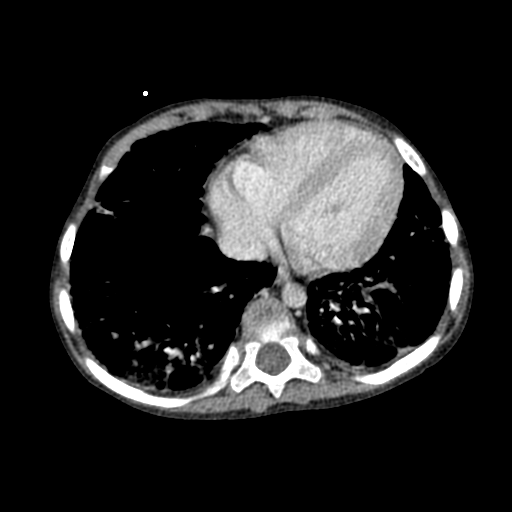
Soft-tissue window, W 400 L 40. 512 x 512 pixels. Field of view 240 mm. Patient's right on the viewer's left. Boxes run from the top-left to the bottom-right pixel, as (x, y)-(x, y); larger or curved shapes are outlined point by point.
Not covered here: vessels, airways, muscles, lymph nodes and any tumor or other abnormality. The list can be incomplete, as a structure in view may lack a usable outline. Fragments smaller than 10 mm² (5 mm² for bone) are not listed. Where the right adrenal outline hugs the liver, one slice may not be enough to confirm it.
Axial CT, male aged 4, with intravenous and oral contrast.
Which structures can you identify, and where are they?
[{"structure": "right lung", "location": ["outline (191, 124) (256, 126) (254, 132) (232, 143) (211, 162) (197, 197) (202, 221) (195, 237) (211, 240) (229, 260) (268, 264) (275, 274) (269, 284) (252, 288) (233, 327) (231, 340) (202, 380) (193, 387) (173, 390) (116, 375) (107, 368) (101, 360) (102, 352) (89, 345) (84, 334) (90, 327) (104, 324) (108, 330) (106, 337) (114, 340) (118, 336) (118, 317) (115, 314) (93, 317) (92, 314) (100, 311) (98, 307) (83, 312) (77, 308) (70, 271) (74, 243) (88, 214) (93, 212) (109, 216) (112, 220) (119, 219) (112, 209) (103, 205) (98, 193) (120, 161) (132, 151) (133, 145) (161, 132) (169, 133) with a hole (226, 278) (232, 283) (225, 291) (236, 292) (233, 300) (226, 299) (220, 304) (218, 294) (199, 293) (202, 287) (221, 283) with a hole (140, 290) (142, 293) (133, 302) (136, 313) (131, 308) (119, 313) (115, 310) (118, 303) (129, 301) with a hole (200, 318) (204, 320) (206, 332) (214, 332) (204, 341) (216, 343) (213, 351) (197, 347) (185, 337)"]},
{"structure": "heart", "location": ["outline (314, 120) (330, 120) (374, 132) (397, 151) (402, 189) (384, 238) (365, 261) (345, 269) (303, 272) (268, 255) (262, 260) (224, 255) (216, 242) (214, 221) (206, 204) (215, 178) (231, 158) (254, 139) (279, 128)"]},
{"structure": "spinal canal", "location": ["(256, 344)-(290, 375)"]},
{"structure": "esophagus", "location": ["(277, 269)-(292, 285)"]},
{"structure": "left lung", "location": ["(309, 296)-(316, 308)", "outline (406, 166) (421, 179) (439, 211) (441, 222) (437, 227) (449, 258) (443, 309) (432, 331) (417, 343) (411, 342) (404, 326) (394, 322) (372, 294) (376, 290) (384, 290) (401, 301) (404, 289) (387, 274) (381, 279) (379, 269) (369, 274) (363, 271) (380, 251) (399, 217) (406, 188)"]},
{"structure": "skeleton", "location": ["(59, 290)-(74, 329)", "(61, 225)-(75, 261)", "outline (88, 359) (94, 362) (114, 378) (133, 388) (140, 390) (145, 394) (159, 398) (189, 400) (181, 405) (165, 407) (145, 403) (127, 397) (108, 387) (99, 380) (88, 367) (86, 363)", "(102, 166)-(111, 173)", "outline (231, 347) (234, 347) (237, 351) (237, 362) (229, 371) (229, 374) (223, 385) (216, 391) (212, 393) (207, 393) (221, 380) (224, 371) (224, 364)", "outline (286, 322) (288, 325) (278, 333) (279, 339) (282, 340) (289, 337) (297, 339) (297, 349) (299, 352) (309, 363) (319, 369) (320, 376) (318, 380) (312, 381) (301, 377) (291, 377) (284, 382) (277, 397) (266, 383) (256, 379) (239, 391) (233, 389) (231, 379) (241, 368) (246, 357) (246, 345) (251, 342) (257, 342) (259, 344) (254, 363) (264, 373) (270, 376) (276, 376) (290, 364) (292, 359) (286, 348) (278, 340) (269, 339) (264, 341) (262, 339) (264, 331) (267, 331) (272, 325) (277, 327) (281, 323)", "(308, 341)-(314, 351)", "outline (433, 337) (436, 337) (438, 339) (434, 348) (422, 360) (398, 375) (382, 383) (377, 384) (366, 383) (357, 379) (364, 376) (376, 374) (387, 369) (398, 360) (405, 357)", "(396, 139)-(425, 173)", "(442, 211)-(457, 244)", "(450, 269)-(462, 309)"]},
{"structure": "outer skin contour", "location": ["outline (294, 95) (342, 100) (379, 114) (409, 139) (425, 161) (463, 232) (471, 259) (471, 304) (457, 340) (437, 362) (404, 383) (367, 399) (324, 409) (244, 419) (178, 419) (136, 409) (101, 390) (81, 373) (71, 359) (58, 334) (50, 306) (50, 280) (58, 244) (99, 153) (117, 133) (147, 114) (171, 104) (197, 99)"]}]